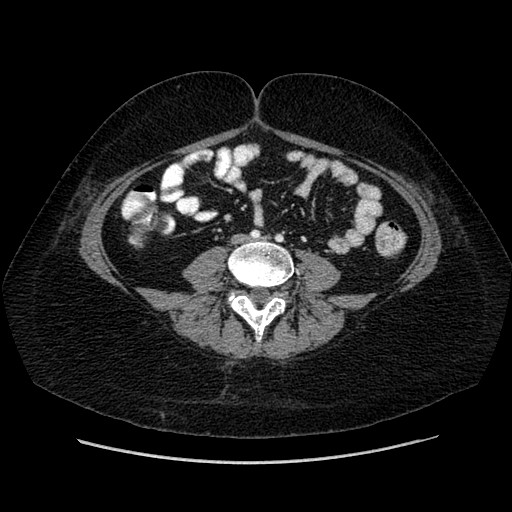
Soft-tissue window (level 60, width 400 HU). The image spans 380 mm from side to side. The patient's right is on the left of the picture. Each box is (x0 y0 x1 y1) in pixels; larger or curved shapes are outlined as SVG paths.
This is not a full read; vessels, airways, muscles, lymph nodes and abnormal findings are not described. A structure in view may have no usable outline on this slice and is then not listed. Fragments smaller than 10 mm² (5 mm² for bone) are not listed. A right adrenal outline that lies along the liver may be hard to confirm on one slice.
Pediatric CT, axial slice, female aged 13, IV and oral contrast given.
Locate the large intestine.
At (120 186 174 250); (376 220 407 262).
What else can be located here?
- Small intestine: outline M205 149L212 150L213 155L211 158L194 163L184 171L182 177V191L185 195H196L200 197V206L203 209H217V214L212 219L207 222H201L191 216L182 214L174 202L162 201L160 198V190L162 187V176L171 164L194 152Z; outline M248 141L259 142L264 146V148L241 170V179L248 186L245 192H241L234 185L227 181L223 179H216L213 175V170L216 152L218 149L225 146L229 150H232L236 145Z; (249 188 264 227); outline M298 150L311 153L316 158L337 159L353 169L362 183L374 184L380 189L381 212L376 219L375 227L365 236L363 243L359 246L340 254L328 245V240L333 235H342L350 227L354 209L359 200L354 189L343 183L330 169L326 168L312 183L308 197L297 196L295 189L309 173L301 167L299 160L292 162L288 158L289 152Z
- Skeleton: (228 242 293 286); outline M232 295L234 297L244 295L251 302L253 307L258 311L262 310L275 297L282 299L285 304L283 311L281 310L273 317L269 323L264 326L261 338L257 340L255 337L256 331L254 328L243 316L231 306V300L229 298Z
- Outer skin contour: outline M208 70L233 74L254 88L286 74L307 72L338 76L379 93L423 131L474 198L511 259L510 292L499 332L474 385L420 411L364 429L285 439L240 440L145 429L51 395L36 384L18 349L1 292L2 279L26 233L71 161L117 108L158 82Z